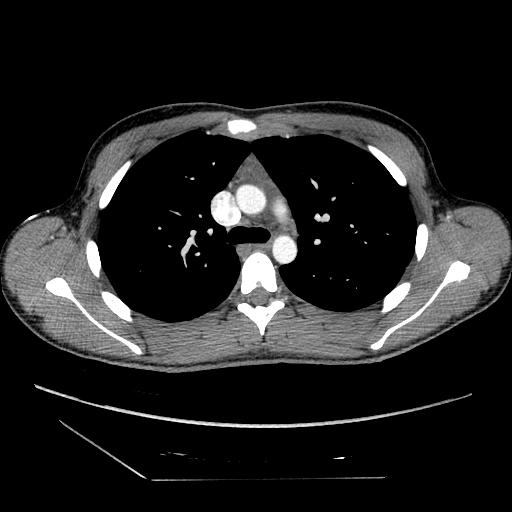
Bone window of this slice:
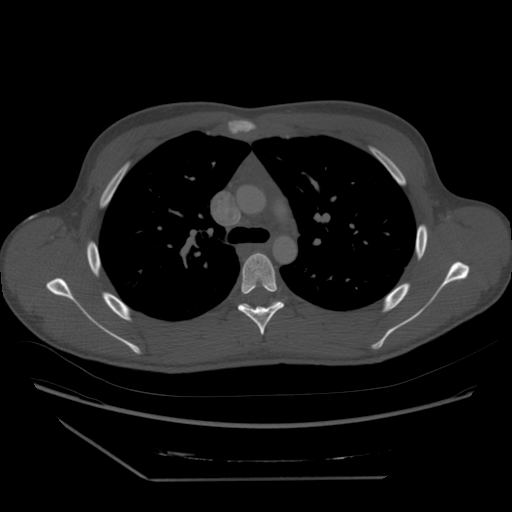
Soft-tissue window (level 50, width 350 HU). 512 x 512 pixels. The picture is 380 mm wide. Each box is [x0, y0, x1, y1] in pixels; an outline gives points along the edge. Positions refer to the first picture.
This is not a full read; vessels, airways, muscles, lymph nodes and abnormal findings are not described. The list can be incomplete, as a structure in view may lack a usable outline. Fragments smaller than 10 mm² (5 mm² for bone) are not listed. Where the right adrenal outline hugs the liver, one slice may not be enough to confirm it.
Axial CT image, male aged 15, IV and oral contrast given.
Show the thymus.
Outline 250,154 253,154 255,156 269,177 270,181 265,182 237,178 235,176 235,173.
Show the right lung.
Outline 195,130 207,136 224,136 250,145 259,140 261,146 257,156 251,151 243,158 225,186 209,200 209,214 225,229 225,244 229,243 228,234 233,228 244,228 247,240 231,244 239,262 239,273 233,286 224,299 205,312 190,319 168,321 137,311 122,300 102,266 98,238 106,209 132,167 161,144 with a hole 169,209 175,209 182,215 177,216 with a hole 209,227 214,229 209,237 205,232 with a hole 191,229 202,231 196,235 198,247 190,249 185,268 179,249.
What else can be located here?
Vertebral canal: [250, 287, 267, 304]
Esophagus: [251, 244, 269, 251]
Left lung: outline 321,135 342,140 372,156 401,188 415,219 413,252 397,282 380,299 345,311 326,309 306,300 282,278 280,268 290,264 298,255 300,233 288,199 264,166 266,138 277,136 288,140 with a hole 309,176 317,181 318,191 309,182 with a hole 325,211 330,215 328,222 322,224 313,218 316,212 321,214 with a hole 316,237 322,241 318,246 312,243
Bone: outline 56,277 60,277 66,282 74,298 99,324 116,335 136,345 139,348 140,353 138,354 134,352 123,342 101,329 90,320 69,298 58,296 52,293 46,287 46,283; [86, 242, 100, 275]; outline 127,162 129,162 129,165 117,184 109,201 104,206 101,207 100,198 103,191 114,175; outline 104,292 113,294 128,308 130,318 129,320 121,318 111,310 102,297 102,294; [228, 120, 254, 133]; outline 274,301 281,301 284,305 282,308 276,311 271,317 266,324 264,332 262,334 260,333 257,325 237,308 238,304 241,303 246,303 252,308 255,308 256,306 267,307; [241, 252, 277, 294]; outline 370,146 379,150 398,167 406,180 404,184 400,184 393,177 388,169 372,153 369,148; outline 455,261 460,261 469,266 470,269 467,276 464,279 455,280 446,284 417,316 395,329 388,335 380,347 374,349 371,345 378,341 387,330 413,315 429,301 443,281 449,267; outline 403,283 409,284 409,289 403,299 395,307 385,312 383,311 386,296 396,287; [416, 225, 428, 259]
Body surface (skin): outline 325,100 365,104 401,118 425,142 435,170 449,191 487,204 505,217 510,224 510,281 488,307 404,353 372,363 269,363 169,373 123,367 67,353 37,336 9,306 1,292 1,243 24,220 56,206 71,193 91,146 119,120 147,108 183,102 260,108